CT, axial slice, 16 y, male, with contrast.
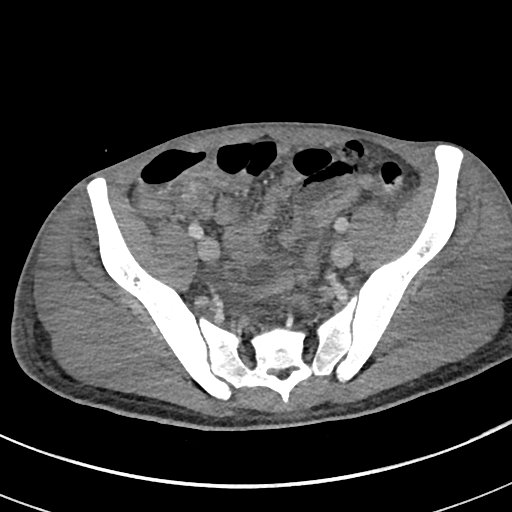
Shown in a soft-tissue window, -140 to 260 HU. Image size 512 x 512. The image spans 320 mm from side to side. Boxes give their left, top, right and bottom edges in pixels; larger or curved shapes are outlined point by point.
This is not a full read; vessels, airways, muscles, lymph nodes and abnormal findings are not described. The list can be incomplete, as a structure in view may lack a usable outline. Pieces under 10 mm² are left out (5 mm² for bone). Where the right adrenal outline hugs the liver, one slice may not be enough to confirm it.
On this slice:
Small bowel: outline (352, 137) (360, 138) (366, 144) (369, 163) (383, 195) (377, 196) (363, 189) (351, 206) (335, 215) (314, 285) (268, 295) (253, 303) (234, 296) (223, 278) (222, 226) (210, 219) (185, 220) (177, 217) (171, 193) (173, 185) (205, 163) (212, 164) (226, 176) (239, 175) (248, 167) (258, 139) (329, 149)
Large bowel: outline (171, 147) (196, 151) (206, 150) (208, 157) (172, 184) (170, 196) (174, 207) (171, 213) (160, 218) (148, 217) (138, 209) (136, 202) (139, 187) (138, 171) (158, 152); outline (236, 141) (252, 142) (253, 147) (245, 168) (235, 175) (229, 175) (217, 167) (215, 163) (216, 151) (220, 145); outline (283, 294) (305, 295) (309, 300) (312, 312) (307, 315) (287, 313) (266, 321) (254, 319) (248, 314) (250, 309) (260, 301) (269, 297); outline (386, 158) (391, 158) (397, 161) (405, 170) (405, 183) (403, 187) (394, 194) (389, 194) (385, 191) (378, 176) (378, 167)
Bone: outline (440, 145) (457, 148) (462, 153) (456, 180) (455, 221) (447, 241) (409, 281) (380, 338) (359, 369) (348, 379) (338, 377) (337, 369) (346, 358) (346, 352) (328, 374) (312, 372) (300, 380) (289, 391) (287, 401) (267, 386) (236, 387) (216, 374) (214, 376) (227, 385) (230, 394) (224, 399) (209, 393) (178, 359) (145, 306) (107, 272) (102, 262) (87, 189) (88, 184) (98, 177) (105, 180) (108, 203) (131, 255) (150, 276) (179, 296) (200, 331) (202, 318) (233, 334) (238, 339) (237, 356) (252, 371) (258, 364) (252, 343) (255, 337) (275, 329) (299, 332) (304, 335) (300, 358) (311, 368) (320, 344) (319, 328) (359, 295) (378, 268) (402, 256) (421, 233) (438, 182) (435, 150) with a hole (206, 342) (210, 348) (210, 366) (206, 361) with a hole (288, 365) (300, 368) (285, 380) (266, 373) (270, 367)
Body surface (skin): outline (248, 122) (337, 124) (404, 140) (451, 142) (475, 155) (511, 200) (510, 360) (455, 385) (370, 415) (299, 427) (231, 432) (200, 431) (117, 415) (65, 399) (31, 378) (18, 363) (12, 348) (14, 298) (28, 252) (54, 207) (83, 179) (112, 164) (164, 146) (191, 132)